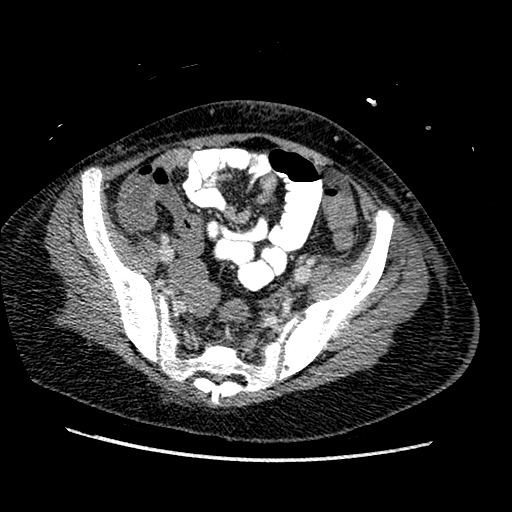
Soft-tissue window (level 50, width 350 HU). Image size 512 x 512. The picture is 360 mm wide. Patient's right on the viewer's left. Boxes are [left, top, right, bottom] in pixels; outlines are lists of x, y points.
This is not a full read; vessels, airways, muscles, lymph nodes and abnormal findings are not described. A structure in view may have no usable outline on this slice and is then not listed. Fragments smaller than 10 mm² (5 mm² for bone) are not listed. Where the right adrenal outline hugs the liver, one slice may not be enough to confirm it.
Transverse CT slice, female aged 12, IV and oral contrast given.
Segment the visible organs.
The small intestine is at outline 209,147 239,147 254,151 285,149 308,158 319,173 320,198 307,236 286,254 283,271 255,291 241,285 236,263 221,260 212,249 206,226 211,220 223,226 222,212 214,207 196,205 182,188 192,153; 66.9 cm². The large intestine is at outline 179,146 186,147 190,155 182,167 173,171 169,180 185,207 200,220 204,238 201,258 208,278 218,287 223,299 241,299 245,304 245,318 236,325 220,324 210,313 195,314 169,279 167,271 176,258 172,236 174,219 163,205 156,209 155,225 143,234 128,232 118,219 118,196 126,177 140,164; [323, 170, 356, 252]; 50.3 cm². Bones at outline 96,170 101,174 100,205 110,245 122,264 140,274 150,286 158,330 155,339 155,361 146,357 128,337 113,285 85,233 82,177 85,172 89,171 91,174; outline 161,296 167,308 169,323 166,325 176,340 173,351 176,359 173,363 177,370 183,373 188,368 197,368 203,364 199,361 192,364 186,361 200,357 210,347 221,346 233,350 235,356 243,364 249,366 245,368 241,364 236,364 233,367 235,370 243,370 251,375 266,364 266,348 277,342 280,351 274,370 275,379 268,381 268,385 255,391 242,389 225,396 220,393 216,403 211,398 211,390 205,392 194,384 196,379 205,378 216,386 224,382 234,382 245,388 249,383 246,376 233,371 219,373 197,368 181,380 171,377 160,365 162,356 159,347 162,336 162,316 159,307; outline 381,210 387,212 393,222 384,267 377,283 338,324 336,334 328,338 308,364 280,379 282,369 289,369 283,364 286,341 297,325 306,318 305,311 312,304 341,293 361,271 374,243 375,219; outline 294,318 297,321 285,334 283,340 280,342 279,338 283,332 284,327 288,322. The skin surface is at outline 226,100 277,102 328,118 370,148 415,196 453,258 479,317 479,338 473,357 464,372 446,389 415,407 345,435 301,443 254,444 196,437 132,423 62,397 43,388 32,378 16,344 1,294 1,227 29,199 94,152 177,112.